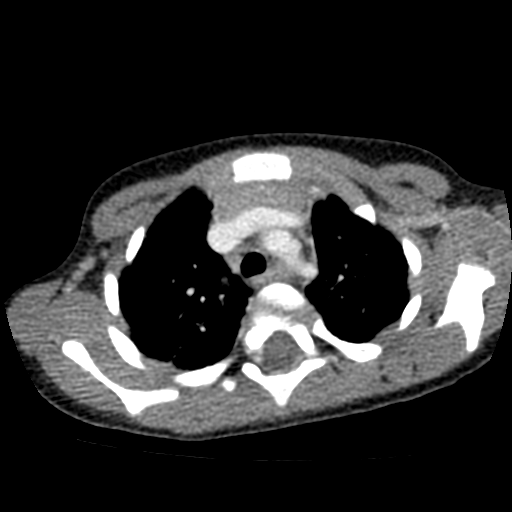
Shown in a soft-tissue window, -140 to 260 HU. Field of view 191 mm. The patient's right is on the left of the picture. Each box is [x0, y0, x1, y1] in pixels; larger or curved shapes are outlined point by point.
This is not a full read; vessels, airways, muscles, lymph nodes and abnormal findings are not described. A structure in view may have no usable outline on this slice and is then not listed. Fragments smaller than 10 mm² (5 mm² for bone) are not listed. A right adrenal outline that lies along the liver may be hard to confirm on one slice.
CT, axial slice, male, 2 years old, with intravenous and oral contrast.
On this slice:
- Spinal canal: [263, 331, 299, 373]
- Right lung: outline 188,193 195,193 209,206 203,240 227,270 217,273 217,300 222,306 226,302 232,286 230,276 236,277 248,290 228,351 195,367 176,362 182,345 164,356 143,351 139,345 141,333 126,317 120,299 124,273 134,265 157,218
- Left lung: outline 332,196 338,198 354,216 373,228 387,232 399,245 405,260 407,300 401,312 361,341 333,332 307,292 309,286 319,286 322,273 313,231 314,207
- Thymus: [215, 182, 305, 219]
- Esophagus: [258, 260, 291, 284]
- Bones: outline 69,340 79,342 84,347 93,363 110,381 130,390 151,391 174,389 178,393 177,397 169,401 147,405 138,413 132,414 113,390 62,351 63,343; [104, 274, 118, 315]; [108, 326, 143, 368]; [126, 227, 143, 261]; outline 234,356 235,357 229,365 210,383 198,386 190,386 184,385 176,381 175,379 180,374 213,366 226,358; [223, 380, 234, 390]; [232, 153, 291, 182]; outline 311,358 324,359 325,362 323,365 313,369 305,375 293,388 285,403 282,405 277,403 267,389 250,378 242,370 244,364 250,363 255,365 264,376 286,374 296,369 303,361; outline 262,312 266,315 270,314 280,318 286,317 288,318 287,321 291,325 302,324 306,328 313,342 315,353 308,355 299,346 293,336 285,329 274,330 265,339 259,349 249,350 245,342 246,334 255,324 254,318; [259, 284, 304, 308]; outline 318,319 321,320 324,327 339,340 354,344 375,344 379,346 381,349 380,352 374,358 363,362 356,361 348,357 336,346 313,332 312,330 314,323; [355, 204, 375, 221]; [402, 238, 421, 275]; [402, 297, 419, 327]; outline 461,263 482,267 488,270 494,277 494,283 486,288 481,295 482,320 477,332 477,338 472,347 468,346 466,330 458,319 438,324 448,305 449,291 457,275 458,266
- Skin surface: outline 279,131 350,134 411,144 435,154 466,176 489,186 510,204 511,278 506,305 510,304 510,309 486,360 459,381 415,399 337,419 208,441 174,441 105,429 80,421 55,407 39,390 22,359 8,320 7,305 21,286 52,268 66,255 97,188 125,166 154,154 225,136